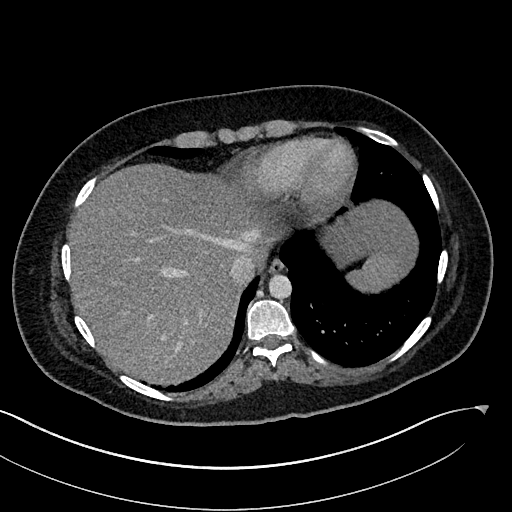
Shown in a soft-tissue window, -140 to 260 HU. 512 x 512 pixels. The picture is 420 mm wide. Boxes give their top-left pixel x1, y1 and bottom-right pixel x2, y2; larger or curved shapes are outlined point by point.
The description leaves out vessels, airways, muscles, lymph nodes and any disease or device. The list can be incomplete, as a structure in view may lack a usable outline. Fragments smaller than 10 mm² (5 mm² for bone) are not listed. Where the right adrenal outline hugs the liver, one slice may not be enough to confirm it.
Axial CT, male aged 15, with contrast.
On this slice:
The vertebral canal is at outline [269, 334, 274, 334, 280, 337, 281, 340, 277, 346, 268, 348, 263, 345, 262, 339]. The right lung is at outline [155, 146, 198, 148, 202, 150, 202, 153, 199, 157, 192, 160, 179, 161, 152, 155, 149, 152, 149, 150]; outline [255, 279, 257, 280, 257, 287, 255, 294, 249, 302, 245, 312, 244, 330, 241, 340, 235, 355, 229, 364, 211, 381, 200, 387, 187, 391, 170, 390, 169, 388, 171, 386, 176, 386, 202, 373, 225, 351, 232, 339, 234, 324, 242, 293]. Left lung at outline [341, 128, 348, 128, 392, 148, 414, 168, 435, 209, 441, 239, 435, 292, 427, 312, 395, 349, 366, 365, 337, 363, 319, 353, 304, 338, 292, 318, 292, 282, 288, 267, 280, 258, 282, 247, 302, 232, 333, 265, 345, 284, 358, 296, 368, 298, 397, 288, 416, 267, 420, 236, 408, 214, 385, 197, 375, 195, 353, 200, 352, 191, 360, 167, 360, 147, 343, 135, 339, 131]. Heart: outline [317, 131, 343, 138, 354, 151, 358, 167, 349, 196, 341, 206, 316, 225, 305, 226, 290, 195, 262, 199, 240, 184, 238, 174, 245, 156, 252, 150]. Esophagus at outline [275, 258, 282, 263, 283, 268, 275, 273, 270, 273, 269, 267]. The liver is at outline [148, 163, 222, 176, 271, 207, 285, 226, 284, 234, 270, 248, 260, 271, 245, 253, 231, 262, 231, 278, 242, 288, 231, 338, 209, 366, 174, 384, 149, 383, 114, 367, 79, 315, 72, 289, 69, 229, 75, 213, 106, 177, 124, 168]; outline [372, 199, 385, 200, 396, 206, 415, 230, 418, 253, 411, 268, 402, 255, 389, 251, 375, 251, 337, 266, 320, 243, 319, 234, 322, 227]. Spleen at outline [380, 253, 398, 256, 406, 263, 408, 268, 407, 273, 397, 283, 384, 291, 378, 293, 367, 293, 355, 288, 344, 277, 352, 270, 361, 269, 369, 256]. Bone at outline [65, 245, 70, 249, 70, 273, 68, 278, 66, 278, 62, 266, 62, 248]; outline [77, 316, 84, 321, 90, 331, 93, 337, 92, 346, 78, 329, 75, 323, 75, 318]; outline [93, 179, 94, 181, 92, 190, 81, 203, 76, 205, 76, 199, 81, 189, 90, 180]; outline [122, 376, 131, 378, 145, 386, 152, 388, 169, 399, 159, 399, 141, 393, 125, 384, 121, 379]; outline [260, 301, 274, 301, 281, 305, 285, 310, 293, 327, 292, 331, 285, 336, 277, 333, 268, 333, 257, 340, 250, 337, 248, 335, 248, 313, 253, 305, 256, 302]; outline [285, 344, 290, 344, 291, 349, 289, 351, 282, 352, 276, 358, 276, 362, 274, 365, 272, 365, 269, 358, 265, 355, 253, 354, 253, 350, 255, 347, 265, 348, 267, 350, 274, 350]; x1=312 y1=352 x2=323 y2=362; outline [364, 128, 385, 134, 391, 138, 395, 143, 383, 143, 377, 141, 367, 135, 363, 129]; outline [426, 318, 429, 318, 430, 322, 425, 331, 408, 349, 393, 359, 421, 322]; outline [424, 175, 429, 179, 433, 186, 437, 196, 437, 207, 424, 183]; outline [444, 251, 447, 254, 447, 263, 443, 277, 439, 281, 438, 265, 440, 261, 440, 256]. The body surface (skin) is at outline [297, 84, 350, 88, 393, 104, 434, 136, 469, 182, 489, 227, 493, 275, 483, 318, 467, 348, 440, 369, 364, 403, 317, 415, 254, 425, 199, 427, 153, 423, 110, 409, 60, 385, 45, 374, 28, 352, 18, 328, 12, 299, 12, 271, 16, 249, 30, 212, 61, 162, 95, 131, 142, 108, 186, 98].